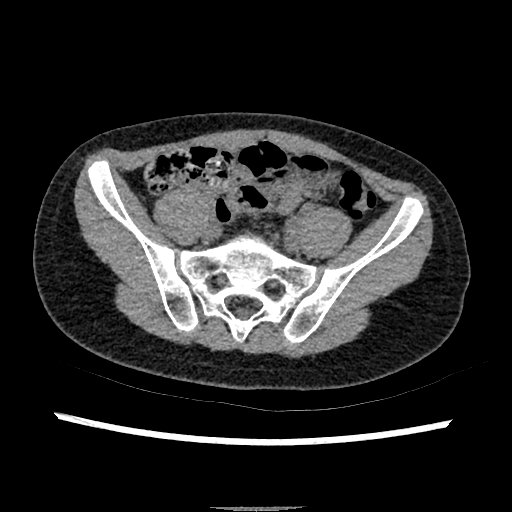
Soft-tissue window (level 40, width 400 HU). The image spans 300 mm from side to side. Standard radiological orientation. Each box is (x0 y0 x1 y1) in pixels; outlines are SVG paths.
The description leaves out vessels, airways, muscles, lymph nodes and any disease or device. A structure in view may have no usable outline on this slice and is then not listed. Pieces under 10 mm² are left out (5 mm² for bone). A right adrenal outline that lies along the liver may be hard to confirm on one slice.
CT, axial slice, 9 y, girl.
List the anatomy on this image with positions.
Large bowel: outline M192 145H209L231 151L234 162L227 189L251 183L278 210L241 212L230 223L224 224L213 218L212 210L215 200L224 196L226 191L219 193L199 185L184 184L161 194L150 192L143 175L148 161L166 150Z; outline M346 169H352L358 172L365 185L372 189L377 196L376 206L372 209H369L359 220H353L349 218L347 213L337 203V199L340 195L338 180L343 171Z. The small bowel is at outline M260 139L270 140L290 152L308 153L325 159L333 169L339 170L333 190L318 199L302 197L294 210L281 214V207L252 181L230 185L238 151Z. Bone at outline M98 161L107 163L119 198L134 225L150 241L173 251L176 273L188 287L197 317V323L192 329L187 331L179 329L173 322L164 306L156 279L140 241L103 206L96 195L88 170L93 163Z; outline M242 238L262 243L278 254L316 269L312 284L289 303L279 321L261 320L239 341L221 316L204 313L200 298L181 269L180 254L183 251H205Z with a hole M220 272L227 274L232 286L212 295L202 282Z with a hole M268 277L286 285L287 293L279 302H273L256 290Z with a hole M231 293L255 296L261 300L263 307L246 321L236 319L223 302Z; outline M407 197L418 200L423 210L411 231L397 245L368 262L350 278L311 333L301 341H290L284 334V329L300 302L316 290L324 271L349 265L369 252L384 236Z. Body surface (skin): outline M209 112H264L310 118L369 136L424 165L451 197L469 253V282L459 319L449 336L424 358L379 379L343 388L290 391L226 389L151 375L103 359L66 335L42 303L32 264L38 212L55 173L74 150L103 132L161 118Z.